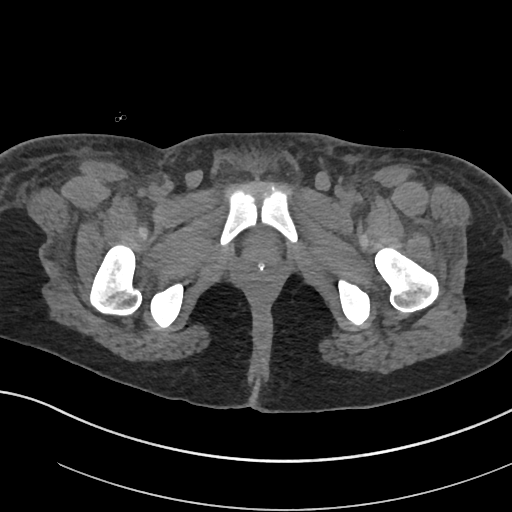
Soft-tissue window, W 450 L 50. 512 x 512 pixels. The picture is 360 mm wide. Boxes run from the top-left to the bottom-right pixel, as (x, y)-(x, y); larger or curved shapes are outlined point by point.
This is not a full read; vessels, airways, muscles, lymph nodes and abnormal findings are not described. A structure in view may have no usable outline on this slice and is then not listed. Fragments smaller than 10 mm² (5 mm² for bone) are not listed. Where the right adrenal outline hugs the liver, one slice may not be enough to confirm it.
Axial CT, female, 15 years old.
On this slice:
- Urinary bladder: (240, 229)-(281, 273); 7.3 cm²
- Rectum: (251, 297)-(269, 312); 1.2 cm²
- Uterus and cervix: (248, 275)-(272, 294); 2.1 cm²
- Right proximal femur: outline (117, 244) (132, 249) (136, 259) (132, 285) (142, 294) (139, 308) (127, 316) (101, 313) (91, 305) (89, 299) (94, 276) (106, 252); 13.9 cm²
- Left proximal femur: outline (383, 247) (394, 248) (435, 275) (439, 292) (434, 302) (414, 312) (402, 312) (390, 304) (390, 288) (374, 263) (376, 252); 13.7 cm²
- Other bones: (150, 284)-(183, 327); outline (237, 191) (241, 191) (245, 194) (248, 194) (253, 198) (253, 203) (256, 208) (255, 223) (253, 225) (249, 225) (243, 228) (227, 243) (222, 244) (220, 242) (220, 239) (230, 213) (230, 198); outline (272, 187) (276, 191) (279, 191) (285, 194) (286, 196) (287, 212) (297, 235) (297, 239) (294, 242) (277, 228) (262, 220) (262, 206) (264, 200) (272, 194); (338, 280)-(369, 324)
- Skin surface: outline (220, 132) (311, 132) (368, 146) (431, 150) (470, 162) (510, 190) (510, 354) (450, 385) (378, 407) (267, 413) (247, 408) (216, 409) (168, 399) (113, 381) (41, 349) (0, 337) (1, 151) (33, 138) (54, 134) (113, 134) (168, 147) (189, 138)